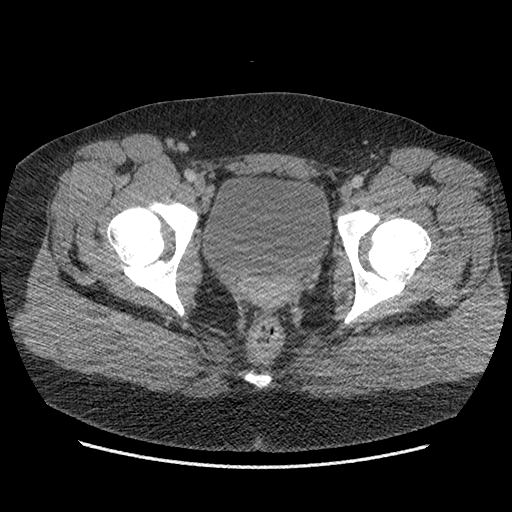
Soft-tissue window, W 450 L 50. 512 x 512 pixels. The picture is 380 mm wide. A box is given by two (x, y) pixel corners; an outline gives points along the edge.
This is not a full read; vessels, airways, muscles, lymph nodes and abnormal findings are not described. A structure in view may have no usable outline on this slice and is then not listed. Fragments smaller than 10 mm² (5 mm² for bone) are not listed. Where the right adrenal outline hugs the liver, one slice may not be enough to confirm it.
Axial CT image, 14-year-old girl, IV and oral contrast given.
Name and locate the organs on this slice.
The right femoral head is at outline (132, 207) (142, 208) (154, 214) (160, 221) (163, 238) (163, 249) (159, 256) (153, 262) (141, 266) (133, 266) (122, 261) (107, 237) (107, 227) (111, 219) (119, 212); 14.6 cm². The urinary bladder is at outline (233, 178) (308, 182) (321, 190) (327, 202) (331, 233) (326, 250) (310, 270) (262, 269) (226, 276) (210, 266) (202, 251) (204, 229) (221, 186); 59.4 cm². The uterus and cervix are at (240, 269)-(302, 307); 10.4 cm². The rectum is at (246, 312)-(283, 364); 8.3 cm². Left femoral head: outline (395, 218) (406, 219) (418, 224) (427, 235) (430, 243) (427, 253) (414, 272) (407, 279) (400, 281) (390, 280) (380, 275) (369, 259) (369, 251) (373, 244) (375, 231) (384, 222); 16.0 cm². The other bones are at outline (156, 202) (168, 205) (172, 203) (182, 204) (197, 216) (191, 237) (176, 269) (175, 290) (183, 307) (182, 314) (148, 289) (136, 285) (126, 275) (123, 268) (125, 264) (133, 267) (146, 266) (158, 258) (167, 262) (174, 255) (176, 251) (174, 230) (161, 216) (158, 217) (148, 209); (246, 373)-(270, 386); outline (359, 210) (365, 210) (379, 217) (379, 222) (359, 239) (357, 254) (361, 266) (366, 271) (376, 272) (387, 280) (403, 281) (405, 284) (401, 292) (391, 299) (378, 302) (369, 310) (346, 322) (346, 316) (354, 304) (356, 283) (338, 229) (338, 219). The skin surface is at outline (256, 92) (308, 94) (396, 114) (440, 134) (475, 144) (491, 158) (510, 218) (510, 293) (487, 364) (466, 400) (451, 417) (390, 439) (325, 451) (283, 455) (231, 451) (202, 453) (143, 443) (88, 425) (52, 407) (36, 386) (16, 344) (1, 293) (1, 218) (20, 162) (40, 146) (60, 136) (133, 108) (170, 100).